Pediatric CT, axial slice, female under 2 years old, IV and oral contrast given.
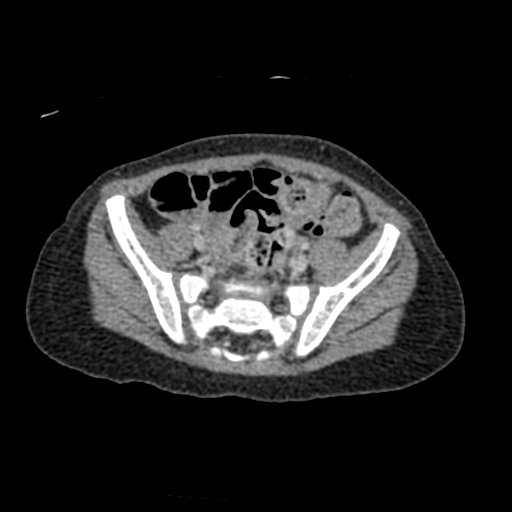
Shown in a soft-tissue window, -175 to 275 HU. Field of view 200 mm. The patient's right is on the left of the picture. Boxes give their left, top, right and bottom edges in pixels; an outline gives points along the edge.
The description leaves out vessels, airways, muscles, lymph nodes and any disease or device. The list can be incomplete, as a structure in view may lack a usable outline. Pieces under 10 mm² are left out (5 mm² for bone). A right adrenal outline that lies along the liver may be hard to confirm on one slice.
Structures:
The small bowel is at outline (244, 166) (280, 169) (279, 191) (269, 195) (255, 186) (244, 191) (227, 213) (224, 239) (221, 241) (210, 241) (197, 223) (181, 223) (164, 217) (154, 209) (148, 198) (150, 185) (166, 172) (186, 170) (209, 174). The large bowel is at outline (285, 174) (322, 182) (334, 194) (343, 188) (351, 191) (359, 200) (362, 223) (356, 232) (340, 238) (316, 237) (298, 231) (282, 263) (269, 272) (257, 273) (242, 267) (231, 256) (226, 241) (227, 220) (234, 205) (249, 190) (277, 197). The bone is at outline (115, 195) (123, 196) (127, 220) (148, 258) (158, 269) (171, 274) (180, 308) (182, 341) (174, 340) (160, 324) (142, 279) (116, 238) (106, 206) (106, 201); left=180, top=274, right=206, bottom=303; outline (230, 298) (260, 302) (266, 307) (273, 319) (288, 315) (294, 318) (295, 327) (281, 345) (276, 344) (274, 336) (267, 329) (259, 328) (250, 332) (242, 332) (235, 331) (222, 324) (214, 325) (203, 337) (200, 337) (192, 325) (188, 310) (197, 305) (212, 314) (224, 300); left=226, top=284, right=261, bottom=293; left=286, top=286, right=309, bottom=315; outline (387, 223) (393, 225) (399, 234) (384, 266) (345, 305) (319, 343) (307, 353) (299, 355) (296, 349) (301, 330) (312, 310) (320, 287) (334, 286) (354, 272) (375, 249). Body surface (skin): outline (231, 133) (294, 133) (328, 140) (365, 160) (411, 201) (449, 262) (463, 297) (463, 338) (457, 353) (442, 369) (418, 383) (392, 391) (296, 402) (261, 402) (229, 397) (196, 397) (142, 384) (109, 381) (66, 367) (38, 347) (26, 321) (26, 297) (32, 272) (44, 243) (84, 189) (116, 166) (192, 140).